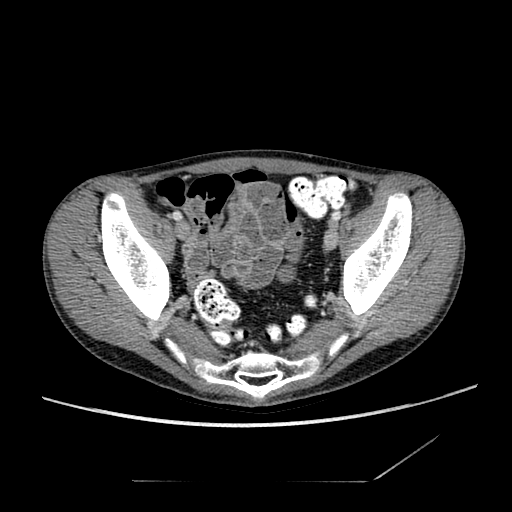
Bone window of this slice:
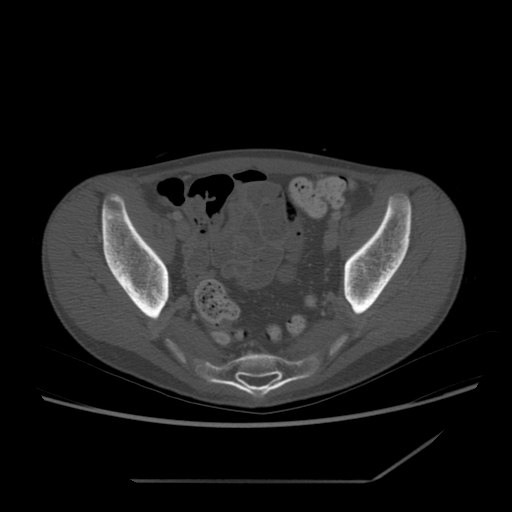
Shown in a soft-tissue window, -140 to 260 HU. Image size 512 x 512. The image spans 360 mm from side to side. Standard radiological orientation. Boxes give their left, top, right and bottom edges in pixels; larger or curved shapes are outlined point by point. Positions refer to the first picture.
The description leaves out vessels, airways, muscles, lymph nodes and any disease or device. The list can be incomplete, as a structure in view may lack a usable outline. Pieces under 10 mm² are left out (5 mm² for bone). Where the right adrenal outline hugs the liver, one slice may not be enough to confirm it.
Axial CT, boy, 14 years old, with intravenous and oral contrast.
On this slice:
The small intestine is at outline (249, 168) (257, 168) (281, 180) (298, 217) (301, 250) (295, 277) (288, 282) (274, 279) (263, 287) (247, 288) (233, 279) (228, 282) (211, 275) (202, 278) (189, 291) (181, 247) (191, 232) (191, 225) (181, 210) (163, 205) (157, 199) (155, 185) (162, 178) (173, 175) (194, 178). Large intestine at outline (206, 278) (214, 278) (223, 283) (230, 299) (241, 309) (240, 315) (231, 325) (233, 327) (248, 326) (253, 333) (252, 337) (229, 347) (218, 345) (212, 338) (204, 326) (193, 300) (195, 286); left=263, top=322, right=283, bottom=345; left=284, top=313, right=307, bottom=336; left=286, top=174, right=357, bottom=219; left=304, top=294, right=317, bottom=306. The bones are at outline (113, 193) (123, 198) (132, 223) (167, 268) (169, 295) (156, 320) (146, 316) (133, 303) (112, 275) (105, 260) (101, 214) (104, 199); outline (166, 339) (170, 340) (183, 354) (185, 362) (183, 362) (170, 348); outline (248, 353) (270, 354) (291, 362) (313, 355) (318, 362) (309, 376) (290, 381) (270, 390) (262, 397) (254, 396) (227, 384) (209, 382) (200, 373) (200, 371) (205, 370) (202, 366) (196, 370) (198, 364) (202, 365) (206, 361) (215, 366) (223, 366) with a hole (282, 361) (293, 372) (289, 376) (281, 372) (277, 366) with a hole (240, 374) (259, 377) (271, 374) (277, 376) (265, 385) (255, 386) (240, 379) (238, 377); left=330, top=335, right=347, bottom=355; outline (395, 194) (405, 195) (411, 206) (408, 248) (400, 266) (378, 298) (367, 310) (356, 315) (343, 294) (343, 267) (354, 250) (375, 231) (385, 212) (388, 198). The skin surface is at outline (254, 148) (291, 150) (411, 172) (439, 187) (461, 220) (465, 257) (455, 297) (436, 329) (409, 355) (367, 379) (331, 393) (266, 409) (232, 407) (187, 397) (119, 371) (85, 349) (60, 320) (44, 280) (44, 233) (60, 201) (82, 182) (102, 174) (198, 154).